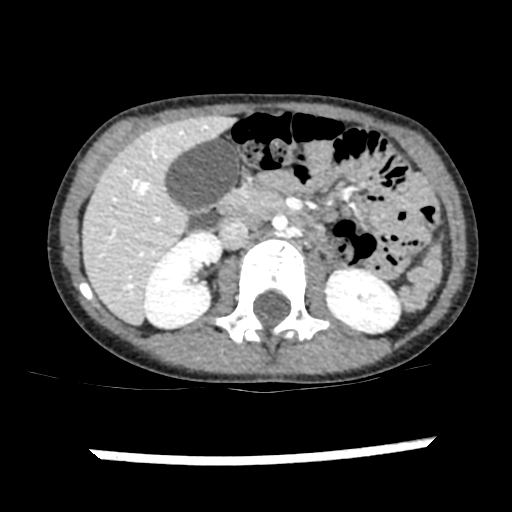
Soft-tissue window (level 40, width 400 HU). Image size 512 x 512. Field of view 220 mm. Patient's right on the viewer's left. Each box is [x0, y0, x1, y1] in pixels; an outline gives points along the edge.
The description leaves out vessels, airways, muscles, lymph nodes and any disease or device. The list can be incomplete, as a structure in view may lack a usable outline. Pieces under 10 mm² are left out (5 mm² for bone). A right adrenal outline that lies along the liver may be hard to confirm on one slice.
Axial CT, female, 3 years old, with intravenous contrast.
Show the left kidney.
Outline 350,268 365,271 381,279 394,292 400,304 400,313 392,326 380,332 369,333 348,325 329,309 325,295 329,276 338,270; area 6.8 cm².
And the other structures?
Liver: outline 210,116 230,117 235,121 220,133 187,145 168,162 163,173 163,190 172,206 184,214 183,232 147,277 141,323 129,323 103,302 86,272 82,228 91,198 113,160 137,138 166,124; area 25.7 cm²
Right kidney: outline 202,233 215,236 221,244 217,260 205,261 189,279 207,288 210,296 207,308 200,316 182,325 161,327 152,323 144,308 146,286 152,271 177,243 193,234; area 8.8 cm²
Gallbladder: outline 211,138 226,140 236,149 239,158 237,179 231,190 219,201 190,211 182,211 171,202 166,193 164,185 166,169 181,151; area 7.7 cm²
Duodenum: [186, 204, 248, 233]; [268, 206, 311, 226]; area 3.1 cm²
Pancreas: outline 235,190 273,191 283,199 284,203 270,207 262,215 253,216 251,215 249,208 244,204 235,202 223,202 223,200; area 1.8 cm²
Large bowel: outline 278,110 329,116 340,120 345,127 342,133 333,139 305,143 296,150 288,164 280,169 256,169 244,160 240,150 232,142 231,128 248,112; [325, 217, 377, 268]; area 12.3 cm²
Vertebral canal: [253, 291, 290, 323]
Small bowel: outline 353,126 375,130 392,141 411,168 428,180 439,201 440,218 432,239 441,244 442,274 439,283 429,291 424,307 418,311 404,310 399,289 410,284 406,275 422,263 427,249 419,252 406,269 392,279 380,277 368,269 379,249 379,235 358,200 368,190 363,180 340,175 329,187 292,193 281,193 254,183 259,173 290,168 297,153 306,145 335,140; [306, 225, 325, 247]; area 25.5 cm²
Bone: [80, 283, 91, 298]; outline 272,240 285,242 303,258 304,308 312,318 329,324 303,339 299,338 294,329 275,332 274,329 289,315 291,303 281,290 269,287 255,297 252,305 253,313 261,326 254,331 259,340 249,340 244,336 237,342 224,327 216,323 216,319 230,315 238,305 244,257 256,246
Body surface (skin): outline 216,93 352,100 404,115 437,139 455,165 469,195 477,229 478,255 474,282 463,308 429,347 402,365 351,384 206,383 173,379 138,367 105,349 81,328 57,291 47,251 52,206 72,160 99,127 127,109 167,98